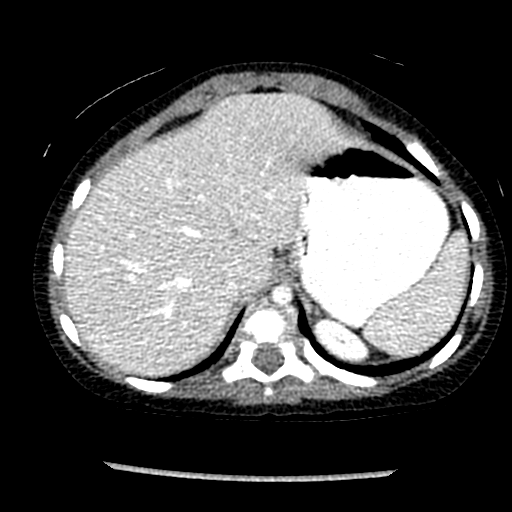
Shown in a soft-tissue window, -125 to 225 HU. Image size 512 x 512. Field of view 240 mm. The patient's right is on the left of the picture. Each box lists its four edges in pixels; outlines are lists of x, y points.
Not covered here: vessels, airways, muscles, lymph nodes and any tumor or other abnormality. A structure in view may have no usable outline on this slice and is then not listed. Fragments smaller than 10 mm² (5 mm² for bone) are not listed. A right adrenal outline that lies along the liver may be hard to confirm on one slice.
Axial CT image, 4 y, boy, with intravenous and oral contrast.
Outlined structures:
Vertebral canal: left=253, top=346, right=281, bottom=371
Left lung: left=299, top=313, right=309, bottom=335; outline (411, 359) (418, 360) (413, 365) (392, 373) (372, 374) (361, 369) (358, 369) (372, 366) (375, 367) (388, 365) (395, 362); outline (374, 129) (379, 130) (396, 140) (415, 163) (406, 159) (377, 140) (372, 132) (372, 130)
Liver: outline (260, 93) (297, 94) (320, 104) (345, 129) (346, 143) (341, 151) (321, 157) (305, 172) (292, 235) (275, 248) (267, 280) (235, 302) (203, 357) (180, 369) (157, 375) (132, 373) (111, 365) (96, 355) (84, 340) (66, 291) (70, 237) (84, 203) (102, 178) (131, 154) (195, 123) (227, 98)
Spleen: outline (458, 229) (463, 231) (466, 243) (465, 278) (457, 312) (444, 334) (431, 346) (410, 355) (390, 353) (368, 341) (364, 331) (375, 313) (410, 291) (429, 273)
Stomach: outline (353, 149) (382, 154) (412, 170) (438, 194) (448, 220) (443, 241) (427, 269) (407, 289) (381, 301) (356, 327) (335, 317) (308, 292) (300, 277) (296, 253) (300, 201) (306, 179) (321, 160)
Left adrenal: left=315, top=306, right=321, bottom=316
Left kidney: left=313, top=320, right=369, bottom=362
Bone: left=53, top=244, right=64, bottom=275; left=60, top=314, right=79, bottom=344; left=72, top=180, right=90, bottom=208; left=126, top=377, right=170, bottom=392; outline (269, 309) (282, 316) (285, 324) (276, 342) (263, 341) (257, 344) (252, 353) (251, 363) (267, 376) (271, 376) (284, 364) (285, 358) (278, 344) (291, 342) (295, 348) (297, 359) (313, 372) (312, 378) (306, 382) (295, 375) (286, 374) (267, 382) (253, 377) (227, 381) (223, 372) (238, 359) (241, 343) (243, 341) (257, 343) (254, 335) (243, 329) (246, 321) (257, 311); left=265, top=388, right=271, bottom=394; outline (307, 343) (320, 358) (333, 366) (353, 374) (370, 378) (375, 383) (370, 386) (352, 385) (347, 384) (331, 375) (322, 374) (308, 360) (304, 354); left=407, top=142, right=438, bottom=175; left=430, top=334, right=460, bottom=367; left=462, top=202, right=479, bottom=239; left=470, top=265, right=483, bottom=305
Body surface (skin): outline (260, 60) (308, 62) (364, 84) (420, 121) (464, 166) (485, 194) (510, 260) (510, 292) (484, 357) (471, 375) (445, 397) (414, 406) (249, 420) (198, 413) (165, 413) (111, 401) (91, 393) (70, 375) (50, 345) (34, 300) (34, 256) (48, 209) (74, 165) (113, 124) (180, 82) (217, 65)